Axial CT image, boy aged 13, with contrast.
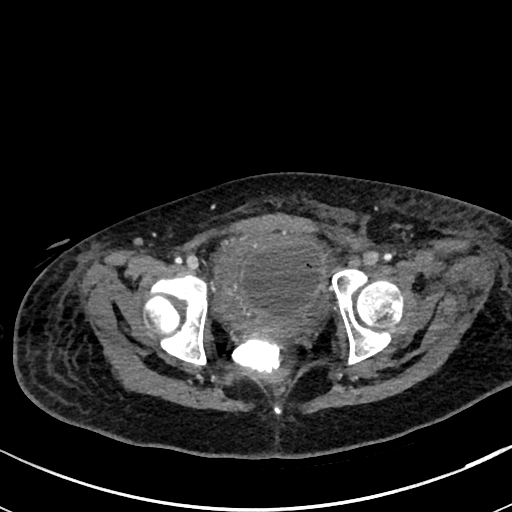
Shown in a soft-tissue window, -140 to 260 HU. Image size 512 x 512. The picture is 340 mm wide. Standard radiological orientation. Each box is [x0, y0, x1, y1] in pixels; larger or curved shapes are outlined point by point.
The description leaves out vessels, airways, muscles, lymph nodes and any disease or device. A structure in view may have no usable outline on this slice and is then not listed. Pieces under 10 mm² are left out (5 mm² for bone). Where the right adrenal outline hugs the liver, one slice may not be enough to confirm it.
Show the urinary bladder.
Outline 280,234 308,235 312,236 313,240 267,246 251,251 241,261 238,285 247,306 265,318 295,322 315,311 326,312 315,328 292,339 244,331 234,325 220,307 216,287 218,266 232,247 251,238.
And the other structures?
Rectum: [231, 339, 295, 381]
Right proximal femur: [143, 295, 179, 335]
Left femoral head: [357, 281, 403, 327]
Other bones: outline 185,276 193,276 205,285 207,307 202,335 205,355 203,364 186,361 172,355 161,344 165,338 172,336 182,328 186,321 188,304 184,299 169,293 161,292 158,295 152,291 152,287 160,280 171,280; outline 343,270 357,270 364,274 367,279 351,294 351,307 356,322 363,328 377,333 385,332 389,335 389,341 383,348 354,363 349,362 350,342 338,298 332,287 334,275
Skin surface: outline 273,172 315,172 388,182 462,200 510,218 511,387 445,421 393,441 292,461 197,457 169,449 128,445 59,421 27,397 14,371 12,329 26,292 40,267 56,248 78,242 130,216 206,188